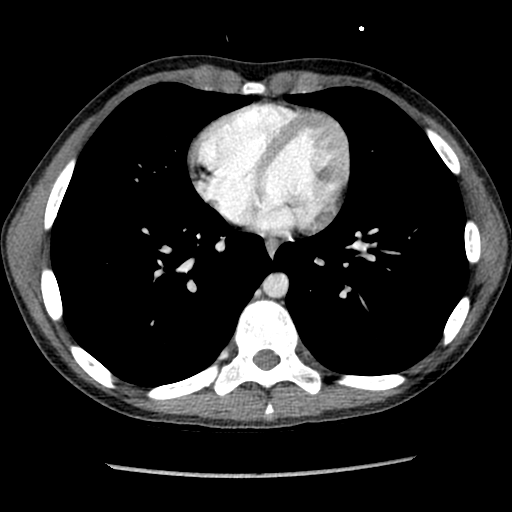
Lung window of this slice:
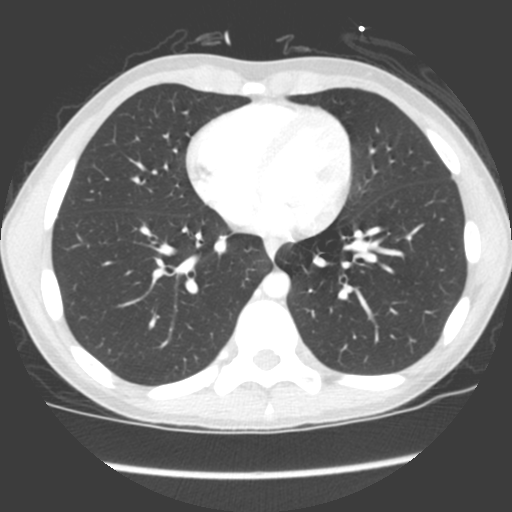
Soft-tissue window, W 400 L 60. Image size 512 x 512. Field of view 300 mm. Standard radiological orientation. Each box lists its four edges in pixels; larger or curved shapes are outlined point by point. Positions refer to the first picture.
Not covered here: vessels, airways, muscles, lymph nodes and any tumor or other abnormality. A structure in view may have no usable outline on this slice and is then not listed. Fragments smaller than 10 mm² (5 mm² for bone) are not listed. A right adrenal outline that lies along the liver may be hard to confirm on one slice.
Transverse CT slice, boy aged 14.
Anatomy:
- Right lung: outline (165, 82) (250, 99) (248, 103) (215, 117) (197, 131) (187, 146) (185, 167) (198, 196) (234, 232) (254, 234) (263, 241) (273, 268) (243, 306) (231, 336) (206, 367) (177, 381) (140, 385) (113, 373) (87, 351) (68, 328) (60, 286) (52, 267) (52, 228) (80, 154) (94, 133) (127, 98) (149, 86) with a hole (221, 235) (226, 236) (226, 249) (219, 254) (213, 245) with a hole (163, 243) (174, 249) (168, 256) (156, 249) with a hole (192, 255) (196, 257) (194, 268) (187, 274) (177, 274) (173, 269) with a hole (157, 257) (164, 263) (166, 273) (153, 283) with a hole (189, 277) (198, 286) (194, 294) (185, 287)
- Heart: outline (262, 101) (323, 112) (340, 125) (347, 138) (349, 174) (343, 194) (332, 214) (321, 225) (301, 235) (260, 234) (234, 225) (201, 197) (190, 175) (190, 150) (203, 129) (234, 110)
- Spinal canal: left=253, top=349, right=280, bottom=371
- Esophagus: left=266, top=239, right=277, bottom=252
- Left lung: outline (329, 88) (360, 88) (374, 92) (407, 115) (451, 173) (463, 206) (463, 251) (467, 277) (461, 296) (432, 348) (408, 367) (392, 373) (361, 375) (327, 367) (302, 340) (286, 304) (290, 278) (280, 268) (278, 249) (287, 242) (297, 242) (326, 229) (342, 209) (350, 189) (350, 141) (342, 124) (320, 107) (288, 99) (296, 94) (312, 94) with a hole (376, 226) (380, 230) (365, 238) (368, 241) (377, 239) (381, 247) (396, 249) (402, 253) (400, 256) (376, 252) (376, 260) (367, 262) (362, 258) (355, 259) (352, 250) (343, 248) (354, 239) (353, 233) (357, 229) (364, 233) with a hole (316, 255) (325, 260) (324, 266) (313, 262) with a hole (345, 283) (354, 289) (342, 300) (337, 294) with a hole (356, 290) (368, 304) (369, 315) (359, 303)
- Bones: left=41, top=271, right=61, bottom=319; outline (72, 161) (73, 169) (71, 176) (57, 209) (55, 217) (51, 224) (48, 227) (46, 227) (44, 224) (45, 209) (52, 188) (60, 174); outline (74, 347) (80, 348) (85, 351) (109, 372) (109, 378) (112, 385) (111, 387) (105, 386) (100, 383) (82, 368) (76, 361) (72, 353) (72, 348); outline (212, 367) (215, 367) (217, 371) (214, 379) (208, 385) (205, 385) (191, 393) (168, 399) (156, 399) (150, 396) (149, 394) (155, 388) (180, 382); outline (257, 301) (274, 302) (287, 313) (296, 334) (293, 350) (295, 355) (303, 365) (319, 376) (320, 388) (316, 393) (312, 394) (288, 379) (268, 384) (243, 381) (221, 396) (215, 391) (214, 386) (222, 368) (238, 355) (236, 333) (240, 318) (244, 310) with a hole (263, 348) (272, 349) (280, 357) (280, 362) (270, 370) (260, 369) (252, 361) (254, 354); left=244, top=83, right=263, bottom=93; left=266, top=405, right=273, bottom=413; left=340, top=375, right=403, bottom=390; outline (428, 131) (433, 132) (441, 138) (455, 154) (459, 163) (459, 170) (457, 172) (452, 171) (445, 163) (432, 143); outline (464, 298) (468, 300) (468, 310) (466, 316) (457, 333) (449, 342) (446, 343) (444, 332) (446, 323) (456, 306); left=465, top=222, right=480, bottom=261
- Skin surface: outline (190, 54) (248, 62) (334, 58) (377, 68) (433, 103) (457, 127) (484, 165) (510, 217) (510, 280) (468, 351) (445, 374) (413, 398) (371, 415) (279, 429) (216, 429) (156, 423) (122, 415) (93, 400) (65, 379) (36, 345) (1, 270) (1, 222) (55, 139) (98, 93) (146, 62)